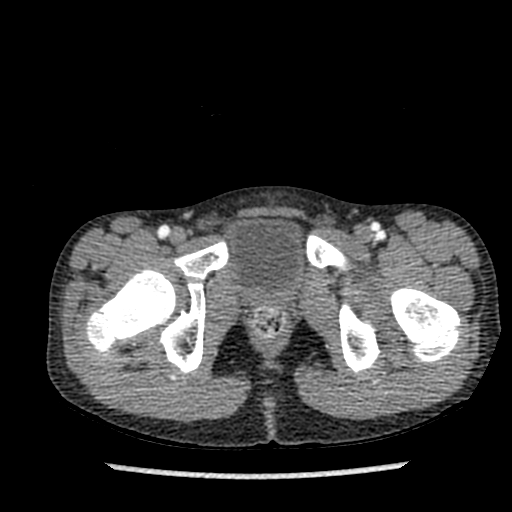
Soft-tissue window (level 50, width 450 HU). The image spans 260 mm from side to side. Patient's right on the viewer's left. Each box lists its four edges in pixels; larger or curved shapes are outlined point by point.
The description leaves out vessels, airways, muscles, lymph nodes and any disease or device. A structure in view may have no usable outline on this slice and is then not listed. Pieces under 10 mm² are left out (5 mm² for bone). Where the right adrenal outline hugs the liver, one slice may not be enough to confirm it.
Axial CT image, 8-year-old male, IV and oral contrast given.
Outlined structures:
- Urinary bladder: outline (250, 218) (288, 219) (305, 227) (305, 271) (301, 287) (294, 296) (285, 299) (249, 297) (241, 295) (234, 288) (230, 278) (229, 245) (223, 228) (236, 220); 15.2 cm²
- Rectum: outline (266, 303) (270, 303) (281, 313) (284, 324) (282, 336) (277, 341) (269, 344) (260, 341) (256, 337) (253, 327) (254, 312) (259, 306); 2.7 cm²
- Right proximal femur: outline (147, 271) (161, 274) (171, 284) (174, 304) (170, 313) (145, 329) (114, 339) (105, 352) (96, 349) (88, 336) (88, 320) (109, 303) (134, 276); 10.2 cm²
- Left proximal femur: outline (401, 288) (428, 296) (446, 305) (457, 314) (459, 330) (453, 346) (447, 353) (432, 359) (423, 359) (416, 354) (393, 307) (394, 293); 8.4 cm²
- Other bones: outline (190, 282) (202, 285) (205, 302) (203, 349) (201, 361) (197, 367) (184, 372) (168, 360) (160, 338) (161, 333) (169, 324) (177, 319) (182, 310) (187, 314) (190, 311) (191, 296) (188, 289); outline (222, 241) (225, 244) (227, 251) (226, 262) (222, 267) (210, 270) (202, 279) (196, 278) (191, 275) (186, 275) (183, 270) (174, 262) (178, 258) (202, 250); outline (311, 235) (315, 235) (321, 238) (340, 252) (345, 261) (344, 266) (341, 267) (338, 265) (329, 264) (320, 268) (314, 265) (309, 260) (307, 254) (307, 242); outline (344, 306) (347, 306) (362, 323) (368, 324) (373, 329) (379, 350) (377, 357) (370, 367) (356, 372) (346, 363) (343, 356) (341, 336) (337, 327) (340, 310)
- Skin surface: outline (268, 185) (305, 188) (364, 204) (430, 204) (458, 214) (472, 226) (493, 264) (499, 329) (489, 359) (470, 393) (430, 422) (384, 439) (341, 446) (261, 445) (241, 450) (205, 449) (150, 437) (108, 423) (66, 400) (52, 383) (46, 351) (52, 275) (70, 237) (85, 223) (105, 214) (181, 207) (231, 190)